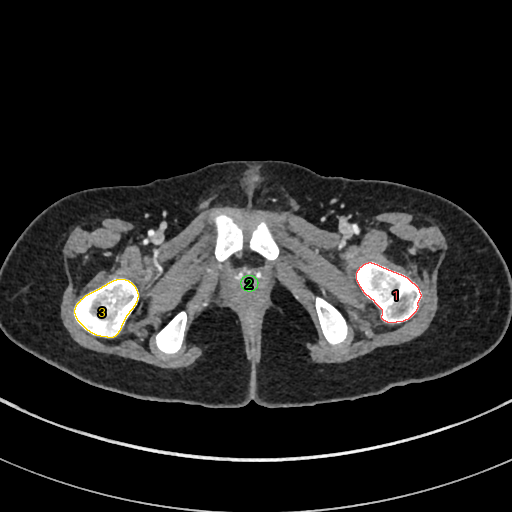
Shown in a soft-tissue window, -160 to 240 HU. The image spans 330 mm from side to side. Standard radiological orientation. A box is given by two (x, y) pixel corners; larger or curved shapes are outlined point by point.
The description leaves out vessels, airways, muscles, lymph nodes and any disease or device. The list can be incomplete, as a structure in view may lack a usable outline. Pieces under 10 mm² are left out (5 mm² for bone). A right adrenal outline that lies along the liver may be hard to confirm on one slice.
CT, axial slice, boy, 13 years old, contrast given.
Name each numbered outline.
1: upper left femur
2: prostate gland
3: upper right femur
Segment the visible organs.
Upper right femur: outline (116, 279) (128, 280) (135, 286) (138, 293) (137, 301) (115, 336) (96, 335) (87, 330) (77, 320) (74, 313) (75, 306) (85, 295); area 10.6 cm²
Prostate gland: outline (246, 275) (252, 275) (257, 279) (257, 287) (254, 290) (247, 291) (241, 287) (240, 281) (242, 277); area 1.0 cm²
Upper left femur: outline (368, 262) (401, 274) (418, 287) (421, 294) (417, 303) (418, 307) (408, 319) (387, 322) (381, 318) (382, 310) (363, 292) (356, 280) (357, 270); area 10.5 cm²
Remaining bones: outline (181, 312) (185, 312) (186, 314) (186, 323) (180, 347) (177, 351) (173, 353) (166, 353) (158, 347) (156, 343) (156, 336); outline (222, 215) (229, 218) (241, 231) (242, 245) (240, 249) (234, 251) (226, 258) (220, 261) (215, 256) (218, 238) (218, 225) (216, 219); outline (261, 223) (265, 224) (272, 240) (278, 249) (278, 255) (274, 259) (268, 259) (250, 246) (252, 235); outline (316, 298) (320, 298) (332, 306) (345, 321) (347, 333) (342, 341) (333, 344) (326, 339) (323, 334) (316, 310)
Body surface (skin): outline (237, 160) (276, 160) (327, 176) (394, 182) (431, 192) (454, 203) (486, 232) (510, 266) (510, 329) (485, 355) (439, 379) (403, 385) (361, 399) (293, 408) (256, 403) (211, 408) (134, 399) (84, 383) (29, 354) (1, 333) (1, 260) (30, 223) (49, 206) (70, 194) (91, 188) (135, 186) (211, 164)